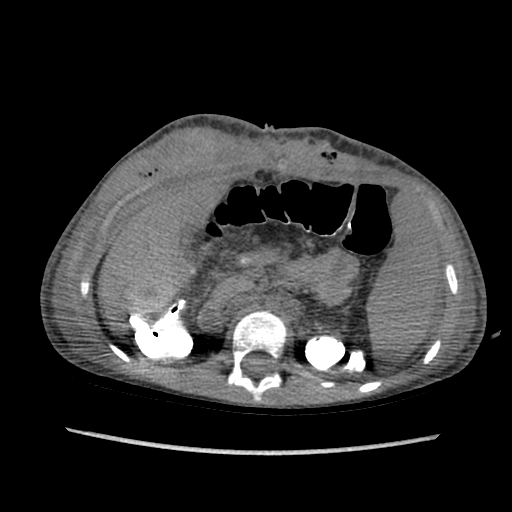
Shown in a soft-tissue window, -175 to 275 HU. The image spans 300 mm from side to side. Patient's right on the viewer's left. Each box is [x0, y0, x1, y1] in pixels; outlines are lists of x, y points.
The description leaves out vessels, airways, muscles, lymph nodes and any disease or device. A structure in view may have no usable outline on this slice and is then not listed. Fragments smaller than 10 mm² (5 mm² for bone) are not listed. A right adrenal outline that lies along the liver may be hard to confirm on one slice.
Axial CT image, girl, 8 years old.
On this slice:
- Spinal canal: [241, 352, 273, 376]
- Liver: outline 216,183 227,183 227,186 211,209 203,217 187,222 179,232 177,247 192,268 185,285 164,307 148,313 131,311 126,318 127,327 107,329 98,306 99,277 104,259 121,229 135,214 164,196
- Spleen: outline 406,187 422,197 435,224 441,257 440,288 433,320 419,347 398,369 381,375 374,361 367,304 396,240 392,200 400,189
- Stomach: [235, 249, 287, 267]
- Pancreas: outline 238,274 246,278 245,283 228,300 221,303 218,298 212,294 212,292 226,278
- Duodenum: [198, 297, 223, 332]
- Small intestine: outline 333,247 338,247 350,254 358,259 360,263 355,282 346,299 339,305 332,306 325,303 304,285 286,279 280,274 280,269 285,263 307,256 319,256
- Large intestine: outline 182,296 187,299 182,313 182,321 194,341 190,353 185,357 172,355 164,355 158,359 144,357 135,343 133,337 134,332 141,329 148,329 153,321; outline 292,177 336,184 347,181 356,186 362,181 384,186 388,191 393,226 389,246 372,257 346,250 340,240 349,216 340,230 329,237 305,232 297,224 270,220 263,224 225,227 224,237 215,242 203,239 202,233 213,209 231,186 241,183 262,185; [304, 334, 345, 370]; [345, 350, 366, 371]
- Skeleton: [82, 282, 88, 293]; [111, 346, 129, 361]; outline 255,312 266,312 275,316 285,328 284,340 278,356 274,356 266,349 250,349 239,362 241,376 248,378 255,388 266,377 273,377 276,374 279,377 279,384 259,393 259,399 256,399 255,394 244,386 229,383 228,381 235,365 234,353 232,351 234,332 243,318; [359, 382, 379, 392]; [424, 341, 439, 363]; [446, 266, 457, 293]
- Outer skin contour: outline 194,114 231,116 262,129 267,126 326,128 384,150 430,180 457,211 483,276 487,324 471,360 452,377 420,389 367,403 297,411 250,409 176,397 101,377 67,361 50,342 40,311 42,277 58,239 94,187 125,154 163,126